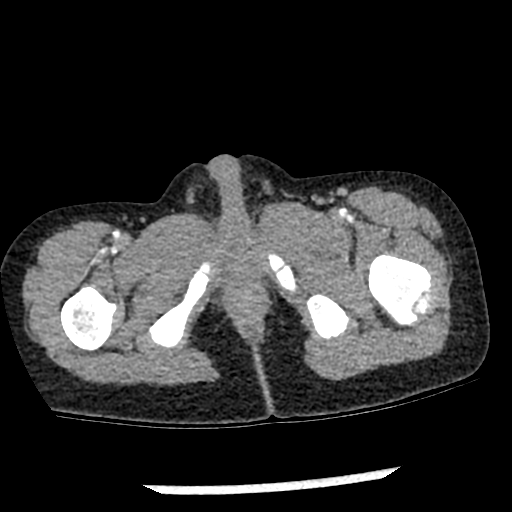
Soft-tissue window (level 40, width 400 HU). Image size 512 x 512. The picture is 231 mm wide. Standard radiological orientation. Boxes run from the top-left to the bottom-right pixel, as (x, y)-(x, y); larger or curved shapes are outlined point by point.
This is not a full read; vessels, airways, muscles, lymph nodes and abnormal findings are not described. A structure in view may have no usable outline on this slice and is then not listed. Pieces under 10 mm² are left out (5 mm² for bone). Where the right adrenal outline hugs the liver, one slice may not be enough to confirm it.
Transverse CT slice, boy, 4 years old, with intravenous contrast.
Structures:
[{"structure": "right proximal femur", "location": ["(61, 287)-(115, 349)"]},
{"structure": "left proximal femur", "location": ["outline (380, 256) (392, 256) (412, 262) (423, 267) (428, 273) (432, 283) (431, 297) (427, 307) (416, 320) (408, 323) (397, 321) (371, 291) (369, 286) (370, 268) (373, 261)"]},
{"structure": "other bones", "location": ["outline (205, 263) (209, 266) (209, 270) (206, 274) (208, 280) (203, 293) (192, 306) (187, 316) (182, 336) (177, 343) (172, 346) (168, 347) (156, 343) (151, 337) (150, 328) (163, 315) (183, 301) (190, 281)", "outline (270, 255) (275, 255) (279, 257) (282, 260) (283, 264) (289, 267) (294, 280) (295, 286) (293, 289) (288, 289) (280, 283) (276, 275) (277, 273) (270, 265)", "(307, 294)-(348, 338)"]},
{"structure": "skin surface", "location": ["outline (224, 155) (260, 157) (301, 176) (371, 170) (406, 172) (441, 189) (454, 203) (469, 229) (481, 271) (489, 337) (478, 367) (454, 383) (377, 407) (325, 417) (278, 419) (221, 428) (194, 429) (88, 417) (66, 413) (50, 404) (24, 362) (1, 302) (1, 253) (27, 225) (47, 212) (93, 202) (146, 201) (157, 196) (189, 166)"]}]